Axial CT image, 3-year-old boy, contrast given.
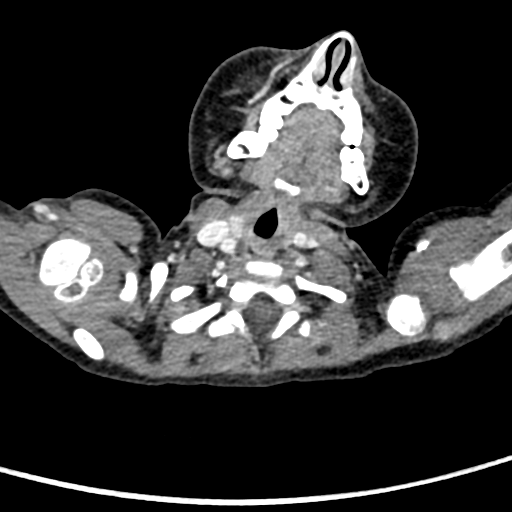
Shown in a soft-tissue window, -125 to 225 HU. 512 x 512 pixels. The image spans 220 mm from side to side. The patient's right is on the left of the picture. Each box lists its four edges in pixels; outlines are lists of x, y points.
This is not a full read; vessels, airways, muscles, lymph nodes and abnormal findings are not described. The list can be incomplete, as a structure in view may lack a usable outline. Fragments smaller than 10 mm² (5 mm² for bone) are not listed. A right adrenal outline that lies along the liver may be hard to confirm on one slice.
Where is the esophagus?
Outline (271, 239) (276, 239) (279, 243) (277, 251) (272, 256) (261, 258) (246, 258) (243, 256) (242, 252) (245, 244) (248, 241) (265, 242).
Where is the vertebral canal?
Outline (258, 300) (268, 300) (277, 309) (277, 312) (272, 320) (267, 323) (254, 323) (250, 320) (250, 306) (255, 301).
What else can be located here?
Bone: outline (64, 239) (76, 240) (89, 247) (87, 257) (77, 270) (74, 278) (76, 280) (82, 277) (81, 269) (86, 263) (96, 259) (101, 264) (101, 276) (87, 287) (81, 297) (71, 301) (57, 298) (54, 292) (58, 286) (56, 284) (46, 284) (40, 278) (41, 264) (46, 250) (53, 243); left=74, top=328, right=103, bottom=358; left=120, top=272, right=136, bottom=300; left=150, top=263, right=167, bottom=299; left=171, top=286, right=193, bottom=301; outline (215, 303) (219, 303) (220, 305) (218, 311) (193, 331) (179, 333) (172, 328) (171, 325) (175, 320); outline (234, 309) (239, 313) (243, 320) (243, 331) (242, 332) (237, 326) (235, 326) (233, 328) (233, 331) (229, 333) (212, 336) (209, 333) (210, 325); outline (330, 39) (317, 69) (311, 73) (311, 79) (318, 93) (325, 85) (337, 93) (351, 88) (361, 115) (362, 135) (357, 147) (364, 157) (363, 166) (368, 181) (363, 194) (356, 192) (341, 178) (339, 154) (346, 145) (341, 139) (344, 123) (331, 109) (320, 109) (313, 102) (299, 103) (288, 114) (281, 116) (283, 124) (277, 130) (278, 135) (268, 143) (261, 156) (232, 158) (227, 154) (228, 146) (239, 133) (258, 131) (260, 114) (266, 101) (299, 75) (318, 48); outline (237, 282) (252, 282) (262, 285) (271, 285) (274, 288) (286, 285) (292, 290) (295, 298) (291, 303) (285, 304) (278, 301) (266, 291) (259, 290) (256, 291) (245, 302) (237, 302) (229, 294) (230, 290); left=246, top=261, right=281, bottom=276; left=272, top=311, right=298, bottom=337; left=275, top=179, right=299, bottom=195; left=296, top=276, right=345, bottom=302; left=301, top=324, right=308, bottom=334; outline (401, 295) (407, 295) (413, 298) (415, 297) (418, 300) (421, 312) (423, 314) (423, 327) (421, 331) (416, 334) (403, 334) (395, 329) (388, 321) (388, 310) (390, 305) (396, 297); outline (510, 230) (511, 237) (508, 245) (511, 257) (510, 274) (476, 298) (469, 299) (450, 275) (450, 269) (457, 268) (463, 264) (472, 264) (487, 246)
Body surface (skin): outline (331, 38) (342, 38) (353, 46) (369, 70) (404, 101) (417, 127) (417, 160) (409, 186) (392, 210) (361, 231) (363, 247) (371, 255) (381, 257) (413, 218) (445, 206) (480, 202) (510, 184) (510, 320) (445, 357) (356, 379) (266, 387) (216, 387) (146, 386) (98, 377) (1, 315) (1, 200) (24, 203) (97, 189) (129, 200) (161, 223) (171, 223) (182, 215) (192, 196) (193, 181) (188, 157) (190, 117) (200, 91) (213, 71) (232, 55) (248, 48) (293, 48)